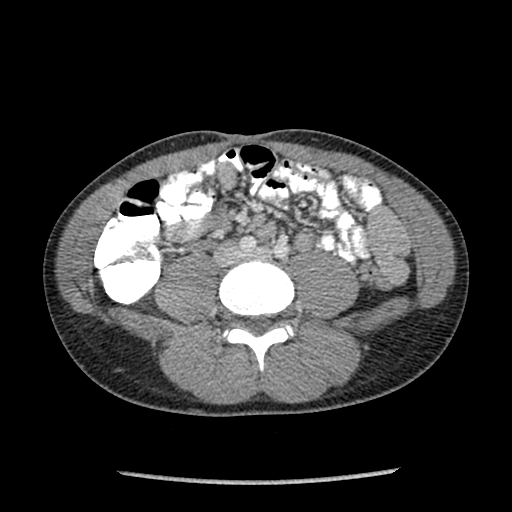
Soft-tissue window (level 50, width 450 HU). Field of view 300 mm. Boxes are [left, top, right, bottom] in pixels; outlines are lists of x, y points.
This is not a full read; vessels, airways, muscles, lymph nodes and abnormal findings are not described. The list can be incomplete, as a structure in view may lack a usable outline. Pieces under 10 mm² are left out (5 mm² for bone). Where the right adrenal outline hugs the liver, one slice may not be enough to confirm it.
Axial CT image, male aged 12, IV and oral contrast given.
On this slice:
Large intestine: outline 148,178 155,179 159,185 155,212 160,228 154,247 160,256 160,273 144,295 123,303 105,291 94,264 94,253 100,235 126,190 136,181; outline 367,260 371,260 376,264 384,278 393,286 391,289 368,287 361,282 356,272 356,268 360,263; 23.1 cm². Small intestine: outline 240,142 257,142 286,158 371,180 381,192 380,202 397,215 409,237 409,250 404,256 409,268 406,281 400,285 392,283 369,256 350,264 325,251 296,248 294,239 301,228 316,233 336,230 330,221 319,218 317,203 309,195 293,197 288,208 283,210 256,198 241,186 228,191 215,186 217,199 225,205 231,225 215,227 183,243 167,239 156,209 161,191 160,178 203,164; [257, 221, 276, 240]; 57.6 cm². Bones: outline 254,260 276,266 288,276 293,285 292,299 279,311 257,315 240,314 228,308 220,298 220,285 224,277 239,265; outline 288,327 291,329 291,334 285,340 273,343 266,349 263,355 263,365 261,367 255,352 247,344 232,343 228,340 225,335 226,332 233,329 240,329 250,333 253,336 258,337 276,328. Skin surface: outline 295,128 335,134 375,150 423,182 452,213 465,241 469,278 463,313 441,355 422,374 391,393 345,407 307,413 228,417 171,413 131,403 95,383 62,344 44,293 44,253 50,233 64,209 84,187 113,164 167,136 197,130 256,136.